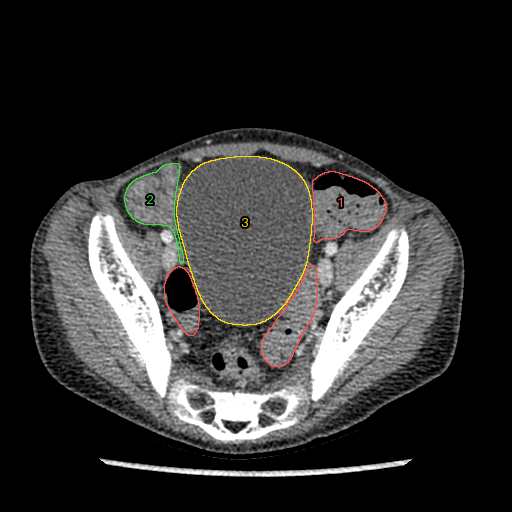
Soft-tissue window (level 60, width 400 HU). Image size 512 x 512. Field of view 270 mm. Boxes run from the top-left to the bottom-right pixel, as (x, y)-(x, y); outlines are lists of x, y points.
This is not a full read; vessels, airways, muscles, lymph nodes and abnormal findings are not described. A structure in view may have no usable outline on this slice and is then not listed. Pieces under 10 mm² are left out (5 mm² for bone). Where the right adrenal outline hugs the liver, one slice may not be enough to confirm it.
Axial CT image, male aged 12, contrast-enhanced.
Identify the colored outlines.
1: large bowel
2: small bowel
3: bladder
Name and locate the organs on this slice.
| Structure | Location |
|---|---|
| Small bowel | outline (169, 163) (178, 163) (180, 166) (174, 200) (174, 219) (183, 254) (182, 263) (179, 262) (178, 247) (173, 231) (166, 225) (143, 224) (136, 221) (128, 213) (124, 202) (126, 189) (133, 180) (155, 172) (162, 165) |
| Large bowel | (164, 266)-(199, 335); outline (309, 265) (315, 266) (317, 271) (315, 279) (317, 295) (313, 315) (289, 361) (281, 366) (272, 366) (262, 355) (262, 339) (294, 295); outline (328, 171) (362, 180) (380, 193) (386, 207) (381, 222) (375, 228) (369, 231) (348, 229) (339, 237) (323, 238) (317, 242) (313, 240) (312, 180) |
| Bladder | outline (234, 156) (266, 157) (288, 165) (304, 180) (312, 208) (307, 262) (299, 281) (274, 315) (260, 323) (247, 325) (224, 322) (203, 303) (188, 265) (176, 216) (178, 195) (190, 172) (204, 162) |
| Rectum | (210, 343)-(260, 380) |
| Bone | outline (97, 215) (111, 216) (124, 251) (157, 304) (165, 345) (170, 355) (163, 396) (153, 386) (145, 365) (137, 356) (139, 352) (131, 350) (134, 345) (94, 279) (88, 241) (92, 220); outline (184, 384) (196, 386) (206, 393) (237, 392) (263, 395) (285, 390) (300, 398) (293, 410) (284, 418) (286, 421) (295, 418) (296, 421) (254, 439) (217, 439) (200, 426) (184, 421) (175, 413) (179, 405) (170, 395) (175, 391) (173, 388) with a hole (204, 411) (214, 414) (214, 421) (220, 427) (218, 430) (197, 417) with a hole (259, 416) (278, 419) (280, 422) (258, 428) with a hole (222, 419) (251, 422) (245, 429) (233, 434) (223, 427); outline (400, 228) (405, 230) (408, 240) (403, 282) (392, 302) (354, 350) (354, 356) (349, 357) (324, 393) (314, 400) (311, 367) (331, 314) (376, 256) (388, 234) |
| Body surface (skin) | outline (246, 127) (294, 132) (334, 146) (431, 202) (457, 236) (463, 256) (464, 279) (457, 343) (449, 364) (438, 376) (339, 433) (282, 451) (234, 457) (209, 453) (147, 431) (82, 399) (60, 384) (45, 367) (34, 339) (30, 310) (30, 256) (34, 236) (43, 218) (73, 186) (112, 176) (194, 138) |